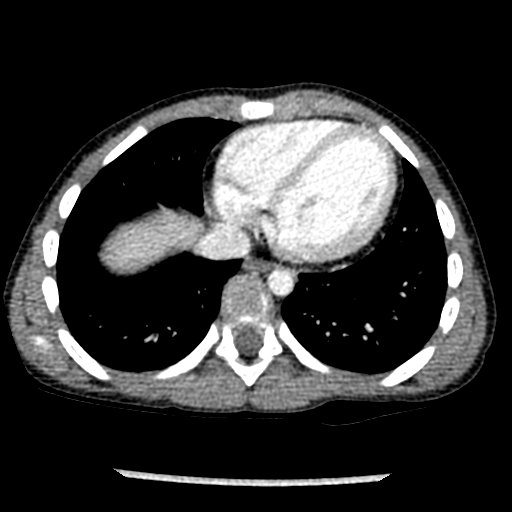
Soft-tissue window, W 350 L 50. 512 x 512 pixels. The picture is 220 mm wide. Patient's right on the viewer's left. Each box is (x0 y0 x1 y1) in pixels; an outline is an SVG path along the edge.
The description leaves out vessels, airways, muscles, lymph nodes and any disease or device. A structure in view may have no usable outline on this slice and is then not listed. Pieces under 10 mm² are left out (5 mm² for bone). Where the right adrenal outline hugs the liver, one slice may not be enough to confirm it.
Transverse CT slice, 4 y, girl, IV and oral contrast given.
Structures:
Right lung: outline M188 118L224 120L233 125L205 158L201 169L199 210L157 200L114 222L94 250L95 261L106 275L121 281L155 272L165 263L185 255L213 262L230 261L233 272L220 285L215 317L201 340L188 353L173 363L154 369L113 367L95 358L80 344L64 317L58 288L60 238L80 194L101 170L154 130Z with a hole M152 331L159 334L158 340L145 344L143 338Z
Liver: outline M157 209L177 210L199 216L203 222L201 234L183 251L170 255L142 271L118 275L106 269L100 261L99 250L107 235L122 224Z
Heart: outline M308 119L342 120L372 130L389 150L394 176L387 208L374 232L352 251L320 262L280 257L260 243L253 242L236 224L215 217L212 204L216 163L235 132L252 125Z
Spinal canal: (238 331 261 354)
Esophagus: (241 257 267 275)
Left lung: outline M405 162L413 167L423 183L441 232L446 279L439 319L422 345L389 369L360 371L323 361L291 330L282 314L284 301L306 278L315 279L322 288L329 287L333 274L361 262L376 249L398 215L406 181Z with a hole M366 321L374 326L375 331L374 336L365 342L361 334Z
Bones: (42 231 58 265); (42 277 58 311); (59 185 79 217); outline M60 330L66 331L73 338L79 346L102 369L107 376L106 378H99L90 373L84 369L69 354L63 346L59 337Z; outline M139 126L144 128L146 132L112 160L106 163L104 162L106 156Z; outline M212 325L215 326L218 337L208 348L201 359L193 367L180 372L176 375L166 377L159 376L163 372L187 357L206 337Z; outline M224 327L230 331L234 347L237 351L235 361L247 367L253 366L264 359L260 357L259 352L264 345L265 332L268 328H271L273 330V333L281 350L271 356V359L264 369L250 385H248L234 370L229 364L228 360L216 351L222 341V332Z; (242 102 272 118); outline M282 323L285 324L287 329L296 341L313 358L325 367L323 371L312 368L300 361L293 350L280 336L279 331L280 325Z; outline M384 125L387 126L406 145L417 160V165H414L403 156L380 133L379 130Z; outline M429 347L433 350L432 354L429 359L417 371L407 378L393 385H385L383 383V381L402 364L422 350Z; (436 200 454 237); (440 298 459 332); (448 254 462 286)
Skin surface: outline M296 82L339 86L378 102L417 130L447 167L475 226L495 301L493 337L473 378L456 391L428 401H344L294 413H194L137 407L69 395L40 382L20 354L1 301V286L38 205L73 155L111 124L170 96L209 87H260Z